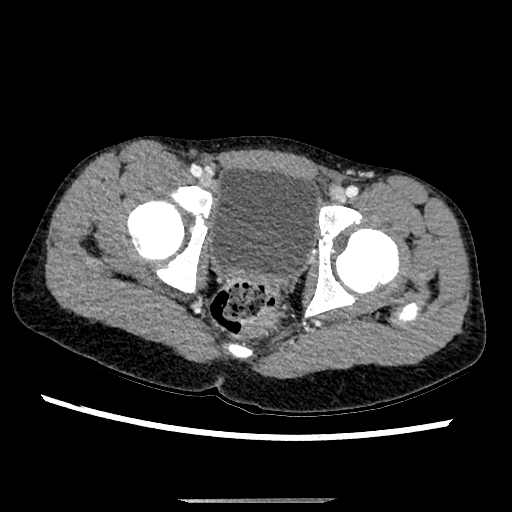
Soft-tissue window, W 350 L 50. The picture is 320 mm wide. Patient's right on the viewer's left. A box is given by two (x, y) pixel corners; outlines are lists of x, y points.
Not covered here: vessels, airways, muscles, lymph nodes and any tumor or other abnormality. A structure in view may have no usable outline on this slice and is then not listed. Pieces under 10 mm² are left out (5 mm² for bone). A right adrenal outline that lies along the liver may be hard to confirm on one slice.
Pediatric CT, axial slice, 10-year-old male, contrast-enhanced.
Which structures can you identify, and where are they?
| Structure | Location |
|---|---|
| Right femoral head | outline (156, 200) (167, 202) (178, 212) (183, 225) (183, 237) (172, 254) (162, 258) (149, 259) (140, 255) (136, 249) (128, 229) (127, 220) (131, 211) (137, 206) |
| Rectum | outline (232, 277) (266, 280) (277, 284) (281, 289) (284, 302) (283, 317) (278, 327) (267, 337) (254, 341) (232, 339) (219, 332) (210, 323) (207, 315) (208, 301) (215, 289) |
| Urinary bladder | outline (232, 165) (278, 170) (309, 178) (316, 185) (320, 200) (315, 238) (307, 262) (297, 275) (275, 281) (226, 273) (212, 264) (210, 233) (218, 176) (221, 169) |
| Left femoral head | outline (360, 229) (373, 229) (386, 234) (397, 247) (399, 261) (397, 273) (392, 279) (384, 284) (378, 283) (371, 291) (365, 293) (355, 291) (346, 285) (336, 271) (337, 257) (346, 248) (350, 236); (398, 302)-(418, 321) |
| Other bones | outline (183, 186) (197, 186) (209, 192) (212, 198) (207, 217) (202, 213) (199, 214) (207, 230) (198, 257) (195, 287) (191, 292) (186, 292) (170, 285) (157, 274) (159, 269) (165, 269) (188, 246) (192, 236) (192, 229) (196, 223) (196, 215) (185, 209) (172, 196) (178, 188); (229, 345)-(251, 357); outline (332, 205) (351, 208) (361, 215) (359, 223) (351, 223) (332, 238) (332, 251) (330, 252) (331, 273) (334, 279) (353, 297) (354, 301) (350, 305) (307, 316) (306, 310) (317, 286) (319, 242) (324, 237) (320, 232) (319, 213) (324, 206) |
| Outer skin contour | outline (144, 136) (186, 140) (234, 136) (288, 138) (349, 160) (405, 172) (433, 186) (459, 209) (473, 240) (485, 318) (485, 342) (479, 357) (463, 371) (393, 401) (345, 411) (286, 413) (237, 403) (214, 391) (181, 391) (141, 381) (36, 334) (16, 314) (12, 289) (20, 262) (48, 204) (65, 178) (84, 159) (109, 146) |